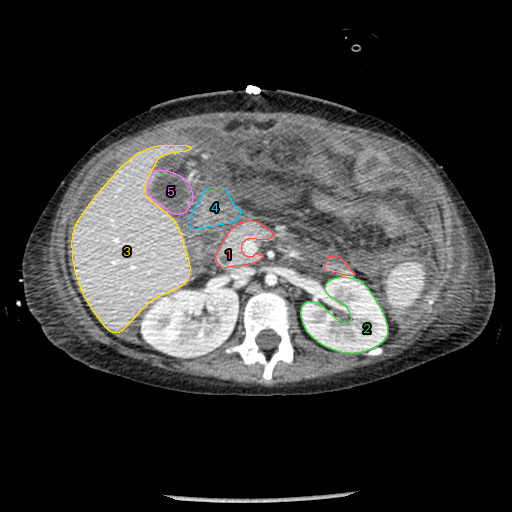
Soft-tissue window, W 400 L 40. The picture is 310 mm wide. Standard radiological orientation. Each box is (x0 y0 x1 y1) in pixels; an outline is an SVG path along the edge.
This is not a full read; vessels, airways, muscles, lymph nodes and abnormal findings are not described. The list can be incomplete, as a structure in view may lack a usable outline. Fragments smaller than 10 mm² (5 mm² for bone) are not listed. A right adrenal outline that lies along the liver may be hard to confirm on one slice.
Pediatric CT, axial slice, 8 y, female, IV contrast given.
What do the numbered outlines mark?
1: pancreas
2: left kidney
3: liver
4: stomach
5: gallbladder
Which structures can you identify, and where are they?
[{"structure": "liver", "location": ["outline M158 145L191 147L161 156L144 187L146 195L177 224L189 261V275L184 284L150 301L121 331L112 332L99 320L82 293L72 260V233L83 211L114 173L138 152Z"]},
{"structure": "right kidney", "location": ["outline M217 288H230L238 297L235 326L220 345L202 355L186 358L165 353L143 338V319L157 301L183 289L209 292Z"]},
{"structure": "gallbladder", "location": ["(147 170 193 214)"]},
{"structure": "duodenum", "location": ["(185 228 225 264)"]},
{"structure": "stomach", "location": ["(189 187 241 229)"]},
{"structure": "pancreas", "location": ["outline M248 220L259 222L274 234L273 237L269 239L248 238L242 243L241 250L245 255L252 256L259 253L263 256L258 261L253 263L221 267L215 258L218 248L231 228L240 222Z", "(324 255 354 275)"]},
{"structure": "spinal canal", "location": ["(255 327 279 348)"]},
{"structure": "left kidney", "location": ["outline M337 277L360 280L378 303L387 324V335L378 345L361 352H341L321 344L306 331L300 311L307 301L318 302L339 320L345 322L350 320L347 308L325 291L326 283Z"]},
{"structure": "spleen", "location": ["(386 261 424 309)"]},
{"structure": "skeleton", "location": ["outline M261 293H271L283 300L286 308L287 334L293 351L289 362L283 360L276 362L269 379L263 376L265 369L263 363L256 361L248 364L238 351L232 349L244 342L246 336L244 312L246 306L254 296Z with a hole M266 326L273 328L282 338L279 350L268 363L265 362L264 357L257 351L258 347L254 340L255 335Z", "(369 348 381 354)"]},
{"structure": "outer skin contour", "location": ["outline M249 87L306 94L375 116L405 133L442 168L475 219L493 264L495 295L491 314L485 327L472 341L395 375L346 389L306 395H206L146 385L100 371L74 359L46 336L23 300L22 261L36 222L74 165L113 129L157 104L193 94Z"]}]